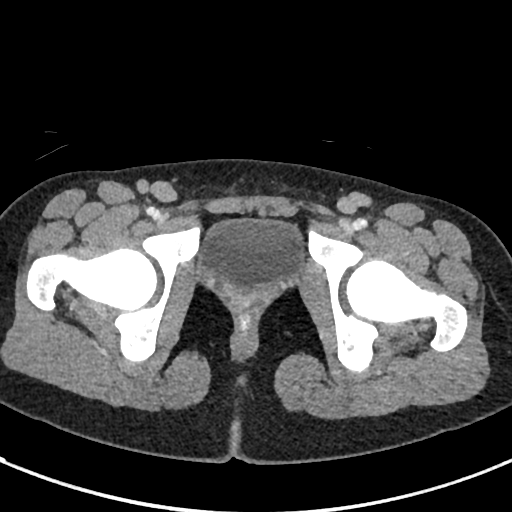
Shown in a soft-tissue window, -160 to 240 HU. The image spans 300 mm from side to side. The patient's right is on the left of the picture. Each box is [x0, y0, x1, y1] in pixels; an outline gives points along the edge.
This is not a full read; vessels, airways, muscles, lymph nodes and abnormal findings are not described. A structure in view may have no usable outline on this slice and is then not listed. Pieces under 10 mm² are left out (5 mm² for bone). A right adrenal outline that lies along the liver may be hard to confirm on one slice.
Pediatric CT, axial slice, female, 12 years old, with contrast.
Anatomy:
| Label | Position |
|---|---|
| Right proximal femur | outline 123,248 141,253 155,271 155,288 142,305 134,308 109,305 82,294 65,280 54,288 52,298 55,306 52,309 40,309 29,299 27,275 32,263 38,258 59,254 83,261 |
| Urinary bladder | outline 240,217 282,220 295,225 304,242 302,267 291,275 258,288 236,285 204,270 199,264 198,254 208,228 220,220 |
| Left proximal femur | outline 372,261 394,266 424,292 443,294 459,303 466,311 466,328 458,344 445,351 436,350 430,345 437,329 432,315 384,322 358,314 348,301 347,283 357,268 |
| Other bones | outline 194,227 199,229 198,248 191,258 179,262 176,266 159,321 154,350 145,359 132,361 121,350 121,334 115,321 120,314 129,309 140,306 153,307 160,300 165,285 159,262 144,249 142,244 147,238 155,235 175,233; outline 311,231 351,244 362,253 355,264 345,269 337,290 338,302 343,313 371,324 377,331 377,336 372,342 371,359 361,371 351,370 338,358 329,283 325,268 309,252 308,243 |
| Skin surface | outline 214,158 289,162 360,176 444,200 481,220 510,249 511,254 510,409 465,429 370,455 319,463 255,465 242,461 194,463 133,453 77,437 1,408 1,210 40,182 67,172 115,170 |